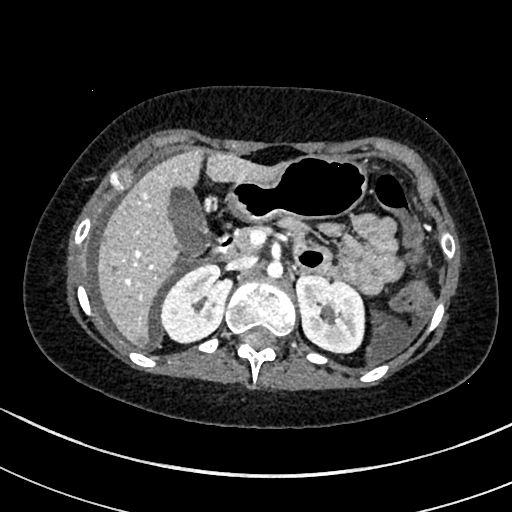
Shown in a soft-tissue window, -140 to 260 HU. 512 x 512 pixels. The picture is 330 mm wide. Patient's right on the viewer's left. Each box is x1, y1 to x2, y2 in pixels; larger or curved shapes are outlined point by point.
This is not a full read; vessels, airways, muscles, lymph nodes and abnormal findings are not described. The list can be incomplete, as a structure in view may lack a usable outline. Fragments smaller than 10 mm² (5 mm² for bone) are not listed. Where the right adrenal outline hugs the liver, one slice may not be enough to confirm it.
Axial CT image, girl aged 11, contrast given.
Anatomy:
- Vertebral canal: x1=247 y1=328 x2=269 y2=349
- Liver: outline [188, 151, 228, 154, 260, 166, 285, 164, 269, 184, 256, 181, 215, 182, 206, 172, 206, 156, 192, 187, 175, 184, 169, 189, 167, 214, 179, 249, 170, 274, 151, 301, 147, 317, 149, 343, 142, 347, 124, 336, 106, 308, 99, 282, 100, 244, 110, 217, 134, 185, 161, 162]
- Gallbladder: x1=169 y1=186 x2=208 y2=255
- Stomach: outline [314, 153, 337, 156, 365, 168, 365, 194, 349, 212, 323, 219, 279, 216, 269, 223, 252, 224, 238, 219, 227, 208, 224, 197, 233, 184, 254, 182, 271, 185, 293, 159]
- Pancreas: outline [248, 226, 264, 226, 272, 230, 270, 234, 260, 229, 253, 229, 249, 232, 249, 243, 253, 248, 259, 249, 260, 252, 258, 254, 244, 254, 238, 244, 238, 237, 240, 231]
- Duodenum: x1=212 y1=233 x2=237 y2=259; x1=295 y1=247 x2=332 y2=273
- Small bowel: outline [282, 218, 302, 221, 309, 228, 305, 234, 305, 245, 295, 253, 293, 252, 293, 237, 291, 232, 285, 228, 276, 225, 276, 222]; outline [363, 212, 371, 212, 379, 218, 388, 216, 395, 220, 397, 227, 394, 237, 400, 246, 396, 256, 406, 265, 397, 281, 387, 282, 382, 291, 373, 296, 362, 293, 346, 281, 330, 280, 326, 277, 338, 259, 343, 241, 340, 237, 323, 234, 316, 228, 318, 224, 337, 222, 344, 223, 353, 233, 350, 221]
- Large bowel: outline [381, 172, 392, 173, 401, 180, 409, 202, 421, 224, 424, 232, 421, 246, 427, 255, 425, 262, 419, 267, 411, 268, 403, 257, 409, 249, 402, 246, 402, 224, 393, 214, 384, 210, 379, 205, 374, 195, 374, 181, 376, 176]; x1=388 y1=280 x2=434 y2=312
- Right kidney: outline [206, 265, 215, 265, 219, 268, 218, 282, 227, 279, 232, 282, 224, 302, 221, 321, 208, 335, 190, 343, 180, 343, 169, 336, 162, 324, 161, 313, 164, 300, 178, 280]
- Left kidney: outline [303, 275, 322, 277, 330, 284, 344, 282, 360, 296, 364, 309, 364, 331, 361, 343, 352, 352, 339, 353, 326, 350, 305, 335, 296, 292, 296, 281]
- Bone: x1=75 y1=219 x2=90 y2=243; x1=78 y1=286 x2=90 y2=314; x1=111 y1=173 x2=121 y2=187; x1=130 y1=353 x2=154 y2=367; x1=199 y1=339 x2=217 y2=352; outline [252, 282, 258, 284, 267, 283, 274, 286, 289, 298, 295, 314, 293, 328, 289, 332, 284, 335, 276, 335, 260, 323, 242, 332, 235, 333, 228, 326, 226, 312, 232, 296, 242, 285]; outline [246, 343, 256, 352, 259, 352, 268, 347, 271, 348, 275, 354, 275, 357, 272, 360, 264, 360, 261, 363, 255, 381, 252, 377, 252, 367, 249, 360, 245, 357, 241, 357, 238, 354, 238, 349, 240, 346]; x1=307 y1=353 x2=326 y2=363; outline [381, 366, 387, 366, 385, 373, 381, 377, 372, 381, 363, 381, 361, 379, 368, 372]; x1=430 y1=304 x2=443 y2=329; x1=441 y1=234 x2=454 y2=257
- Body surface (skin): outline [204, 86, 292, 86, 362, 94, 411, 112, 448, 143, 459, 158, 475, 194, 497, 278, 499, 309, 495, 335, 487, 355, 471, 375, 433, 399, 374, 419, 331, 427, 247, 429, 193, 423, 127, 405, 76, 381, 42, 352, 28, 327, 22, 286, 30, 243, 56, 189, 90, 143, 130, 108, 162, 94]